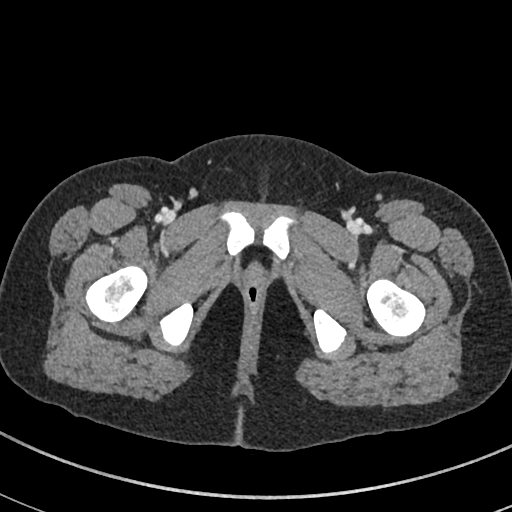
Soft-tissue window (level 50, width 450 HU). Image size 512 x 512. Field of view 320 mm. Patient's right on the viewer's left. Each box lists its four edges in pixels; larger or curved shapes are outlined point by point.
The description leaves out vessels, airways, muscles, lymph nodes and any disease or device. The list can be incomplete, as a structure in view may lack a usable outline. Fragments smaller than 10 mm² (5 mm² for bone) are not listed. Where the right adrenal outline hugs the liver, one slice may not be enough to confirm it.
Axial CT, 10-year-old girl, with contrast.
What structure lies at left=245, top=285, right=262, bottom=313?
Rectum.
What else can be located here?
- Right proximal femur: left=86, top=266, right=147, bottom=321
- Left proximal femur: left=366, top=279, right=424, bottom=336
- Other bones: left=160, top=303, right=193, bottom=345; left=222, top=212, right=254, bottom=255; left=263, top=216, right=292, bottom=258; left=313, top=309, right=346, bottom=352
- Outer skin contour: outline (243, 134) (271, 134) (304, 140) (370, 172) (397, 171) (431, 180) (471, 205) (491, 230) (510, 265) (510, 377) (476, 408) (434, 425) (281, 454) (137, 437) (76, 417) (25, 393) (1, 370) (0, 280) (1, 271) (21, 229) (40, 202) (66, 178) (95, 164) (135, 156) (176, 158) (208, 142)